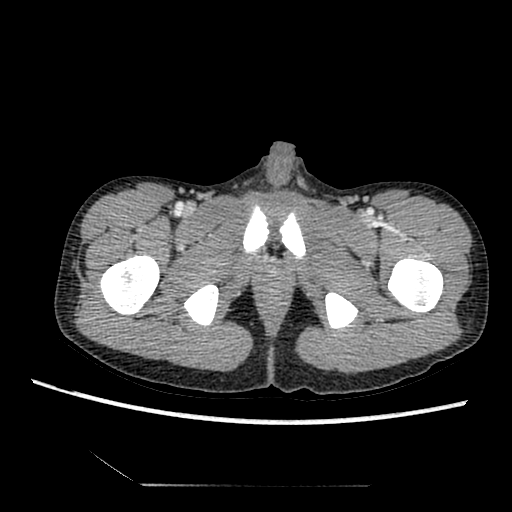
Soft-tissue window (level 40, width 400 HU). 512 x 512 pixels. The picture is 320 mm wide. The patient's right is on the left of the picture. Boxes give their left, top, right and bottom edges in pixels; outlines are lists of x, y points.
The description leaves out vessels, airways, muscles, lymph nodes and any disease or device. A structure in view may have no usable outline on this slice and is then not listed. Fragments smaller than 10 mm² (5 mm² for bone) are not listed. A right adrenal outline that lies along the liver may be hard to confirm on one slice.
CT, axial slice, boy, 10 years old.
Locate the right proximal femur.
Outline (135, 256) (151, 257) (157, 263) (159, 279) (155, 289) (140, 308) (133, 313) (126, 314) (117, 311) (109, 303) (104, 294) (102, 278) (106, 270) (112, 265).
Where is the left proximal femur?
At left=388, top=259, right=442, bottom=312.
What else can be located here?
Other bones: left=184, top=284, right=218, bottom=325; left=243, top=206, right=268, bottom=252; outline (291, 213) (293, 213) (295, 220) (299, 226) (305, 246) (305, 252) (300, 257) (297, 257) (282, 241) (282, 234) (280, 228); left=325, top=292, right=357, bottom=328
Skin surface: outline (278, 143) (290, 145) (317, 178) (332, 186) (352, 188) (386, 181) (422, 182) (445, 191) (466, 210) (481, 235) (489, 275) (485, 325) (472, 346) (420, 375) (373, 391) (319, 395) (262, 389) (217, 394) (177, 389) (130, 377) (90, 356) (62, 333) (54, 310) (62, 251) (72, 220) (96, 190) (112, 180) (127, 176) (156, 176) (193, 184) (222, 182) (251, 167)